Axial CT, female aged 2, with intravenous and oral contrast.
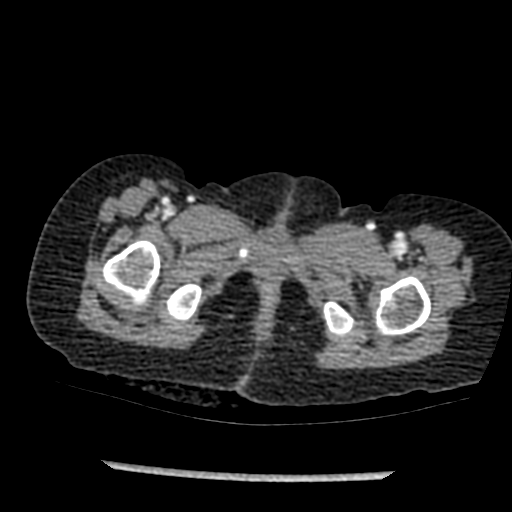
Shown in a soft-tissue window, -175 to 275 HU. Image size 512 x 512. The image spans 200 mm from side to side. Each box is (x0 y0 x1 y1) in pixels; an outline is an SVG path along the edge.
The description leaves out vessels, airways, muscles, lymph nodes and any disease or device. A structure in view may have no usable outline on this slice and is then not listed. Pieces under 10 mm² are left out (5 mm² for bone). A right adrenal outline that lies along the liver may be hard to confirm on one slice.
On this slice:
Right proximal femur: (104 240 160 299)
Left proximal femur: (376 276 430 334)
Other bones: (131 292 151 305); (167 284 201 320); (324 302 353 334); (370 297 379 310)
Outer skin contour: outline M124 154H151L165 158L189 175L197 186L210 183L226 186L256 174L283 172L309 176L328 184L350 206L364 204L380 210L397 196L429 194L481 210L510 230L511 239L506 304L510 309L501 323L485 366L470 383L449 391L411 393L325 407H272L214 387L130 381L105 377L77 367L55 351L35 330L26 301L28 276L38 239L58 199L83 172L103 160Z